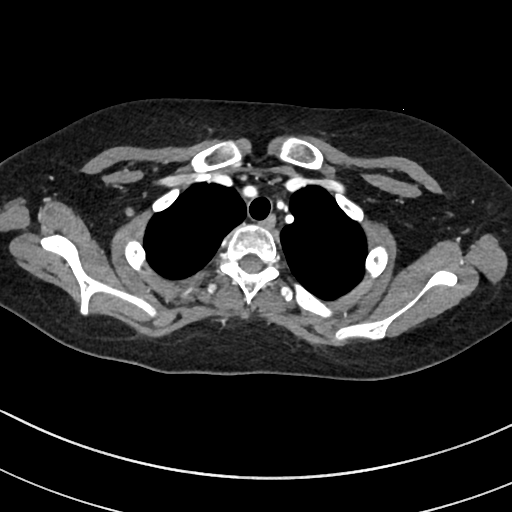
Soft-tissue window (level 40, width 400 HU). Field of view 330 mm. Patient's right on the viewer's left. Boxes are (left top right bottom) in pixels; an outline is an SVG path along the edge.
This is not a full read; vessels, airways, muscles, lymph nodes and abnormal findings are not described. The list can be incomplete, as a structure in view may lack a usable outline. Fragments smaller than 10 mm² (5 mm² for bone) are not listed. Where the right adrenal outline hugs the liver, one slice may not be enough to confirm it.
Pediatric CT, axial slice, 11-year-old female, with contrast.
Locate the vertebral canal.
Outline M248 255H255L261 260L262 267L258 271L251 273L247 272L241 267L240 261L245 256Z.
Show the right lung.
Outline M202 183L232 188L245 205V216L223 236L211 258L201 268L185 277H166L146 257V229L155 214L169 208L190 187Z; area 26.4 cm².
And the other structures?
- Esophagus: (258 213 276 226)
- Left lung: outline M312 185L323 188L334 199L341 210L360 226L366 241L361 279L334 299L318 297L297 280L280 241L282 229L294 221L290 210L291 196Z; area 29.1 cm²
- Bone: outline M55 235L64 237L73 244L77 251L81 268L87 276L112 289L143 300L153 309L154 313L151 315L134 303L115 294L104 291H96L89 297L87 312L83 313L81 311L80 285L67 260L63 256L45 249L41 244V240L43 238Z; outline M131 241L137 242L144 251V258L138 269H135L130 265L125 255L126 247L128 243Z; outline M175 189L178 191L176 198L165 208L155 211L152 207L154 203Z; outline M223 142L233 144L239 152L240 158L236 162L223 167L208 170L205 172L196 171L192 165V160L194 156L209 147Z; (207 283 214 292); outline M246 226H260L270 234L275 246V260L271 262L265 261L256 253L249 251L235 260L237 265L248 274H257L270 266L278 272L273 279L266 282L253 295L249 302L240 285L220 269L222 264L229 261L227 249L234 234L238 229Z; outline M291 138L307 142L318 149L322 155L321 165L318 168H308L284 160L280 156V154L282 152L284 143Z; (282 288 291 300); outline M297 285L304 289L326 307L330 313L326 316H322L308 309L303 308L298 303L296 298Z; outline M336 194L342 195L359 208L363 214V217L360 220H358L348 215L338 204L336 200Z; outline M439 271L451 272L457 278L456 282L452 286L445 284H436L428 288L409 307L396 316L389 323L382 337L372 338L363 335H349L342 338H338L336 336L337 332L342 328L381 321L401 310L418 296L430 278Z; outline M377 247L383 248L387 255V261L383 270L378 275L373 276L366 267V259L368 254Z
- Body surface (skin): outline M149 98L274 102L313 108H373L407 114L443 129L510 183V324L457 355L425 369L387 379L351 381L273 373L212 375L154 371L72 349L2 309L1 160L102 108Z